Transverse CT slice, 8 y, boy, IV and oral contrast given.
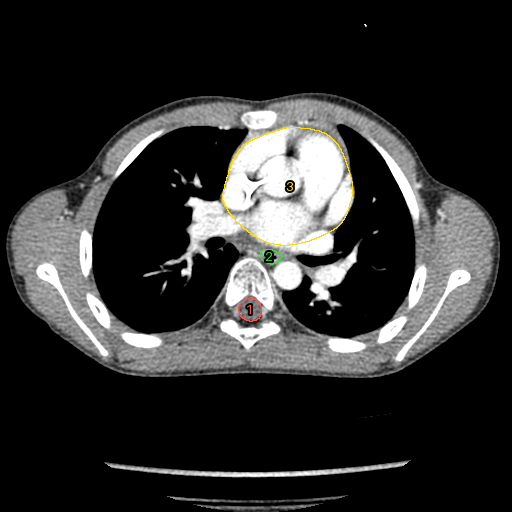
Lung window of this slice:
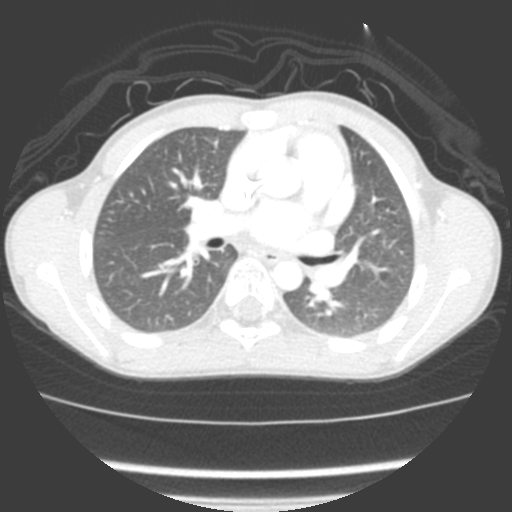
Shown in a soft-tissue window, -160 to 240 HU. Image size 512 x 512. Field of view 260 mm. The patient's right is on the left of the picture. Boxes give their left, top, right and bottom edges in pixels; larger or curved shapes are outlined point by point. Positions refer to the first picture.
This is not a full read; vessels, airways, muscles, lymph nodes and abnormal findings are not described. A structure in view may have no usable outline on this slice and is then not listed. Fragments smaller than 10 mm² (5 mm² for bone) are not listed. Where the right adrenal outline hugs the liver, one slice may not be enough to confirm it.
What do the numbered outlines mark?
1: spinal canal
2: esophagus
3: heart
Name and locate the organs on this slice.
| Label | Position |
|---|---|
| Right lung | outline (202, 127) (242, 130) (244, 135) (229, 156) (218, 196) (206, 199) (189, 195) (182, 204) (191, 212) (183, 229) (188, 239) (183, 251) (141, 276) (149, 278) (171, 273) (177, 268) (179, 276) (184, 279) (184, 288) (192, 278) (196, 261) (210, 258) (213, 248) (207, 244) (212, 238) (223, 241) (217, 250) (223, 252) (229, 244) (237, 256) (217, 294) (198, 318) (176, 329) (143, 331) (121, 319) (100, 292) (94, 274) (96, 222) (114, 183) (148, 146) (175, 130) with a hole (174, 167) (189, 179) (197, 170) (205, 185) (200, 190) (184, 186) (172, 171) |
| Heart | outline (286, 127) (319, 130) (338, 144) (351, 177) (352, 197) (344, 219) (336, 228) (309, 241) (280, 245) (257, 238) (237, 223) (224, 205) (222, 193) (232, 159) (241, 146) |
| Spinal canal | left=238, top=297, right=261, bottom=321 |
| Esophagus | left=260, top=249, right=282, bottom=264 |
| Left lung | outline (342, 126) (358, 134) (381, 157) (401, 193) (413, 233) (413, 270) (400, 303) (381, 324) (351, 334) (321, 331) (309, 326) (290, 310) (284, 300) (286, 292) (297, 289) (307, 279) (310, 292) (306, 296) (309, 300) (307, 305) (314, 308) (323, 302) (325, 310) (317, 315) (330, 316) (343, 306) (331, 290) (344, 281) (358, 262) (362, 237) (347, 252) (334, 246) (336, 233) (356, 198) (350, 153) (340, 132) |
| Bones | outline (43, 263) (50, 263) (55, 268) (59, 282) (70, 305) (78, 317) (107, 352) (106, 355) (102, 355) (89, 336) (73, 318) (66, 302) (57, 288) (51, 283) (43, 280) (38, 276) (36, 270) (38, 266); left=79, top=232, right=91, bottom=274; outline (89, 294) (100, 301) (106, 309) (109, 319) (107, 327) (103, 326) (97, 320) (90, 309) (87, 302) (87, 296); outline (156, 132) (160, 133) (148, 142) (128, 165) (119, 173) (117, 173) (122, 161) (136, 145) (149, 135); left=123, top=333, right=159, bottom=348; outline (229, 320) (234, 321) (240, 329) (259, 329) (263, 327) (263, 324) (268, 324) (270, 322) (274, 323) (279, 329) (276, 333) (257, 339) (247, 348) (238, 339) (222, 330) (220, 324) (223, 321); left=226, top=258, right=273, bottom=308; left=242, top=111, right=276, bottom=128; left=330, top=339, right=363, bottom=352; outline (374, 144) (376, 144) (387, 153) (396, 163) (406, 178) (414, 194) (419, 209) (417, 217) (414, 217) (400, 186) (394, 177) (386, 160); outline (399, 317) (403, 317) (406, 320) (401, 329) (389, 340) (385, 342) (380, 342) (378, 340) (382, 328); outline (457, 269) (465, 270) (470, 275) (470, 278) (465, 283) (456, 286) (448, 293) (444, 298) (434, 318) (425, 330) (410, 346) (402, 359) (397, 360) (396, 356) (398, 352) (422, 328) (428, 320) (444, 294) (449, 276) (453, 271); left=409, top=267, right=426, bottom=306 |
| Skin surface | outline (305, 92) (341, 96) (384, 118) (409, 141) (437, 179) (474, 199) (493, 221) (499, 240) (499, 263) (493, 290) (480, 313) (448, 340) (411, 365) (378, 377) (261, 373) (144, 377) (114, 371) (94, 361) (61, 338) (22, 301) (14, 286) (5, 252) (6, 235) (14, 216) (36, 194) (84, 170) (122, 127) (159, 106) (188, 97) (214, 95) (265, 99) |